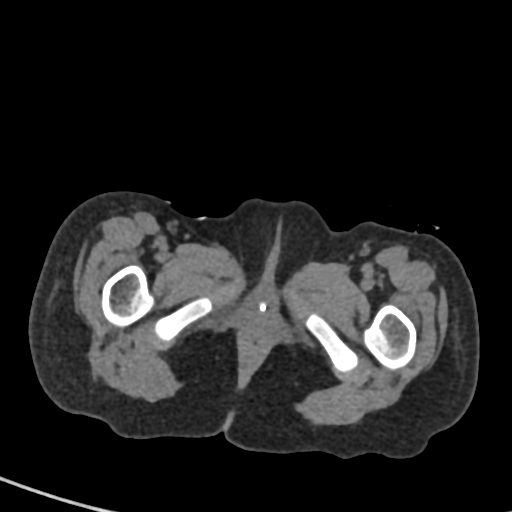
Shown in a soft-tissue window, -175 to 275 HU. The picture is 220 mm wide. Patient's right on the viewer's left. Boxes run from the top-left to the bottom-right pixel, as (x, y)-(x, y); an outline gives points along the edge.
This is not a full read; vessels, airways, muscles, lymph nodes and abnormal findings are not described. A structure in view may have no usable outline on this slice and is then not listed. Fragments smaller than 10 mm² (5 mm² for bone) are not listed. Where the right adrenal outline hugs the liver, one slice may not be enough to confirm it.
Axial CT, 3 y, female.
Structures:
Right proximal femur: (101, 265)-(154, 327). Left proximal femur at outline (385, 304) (398, 308) (413, 324) (416, 331) (416, 344) (413, 356) (405, 365) (397, 369) (389, 369) (381, 364) (367, 348) (363, 339) (364, 330) (370, 327) (376, 313). Other bones: outline (203, 298) (209, 300) (211, 304) (211, 308) (207, 312) (190, 321) (168, 340) (163, 339) (158, 335) (156, 332) (156, 324) (159, 320); outline (313, 314) (322, 319) (337, 337) (354, 353) (357, 359) (357, 363) (351, 369) (342, 371) (334, 365) (325, 347) (306, 324) (309, 317). Skin surface: outline (116, 191) (155, 196) (186, 213) (202, 216) (221, 214) (257, 199) (295, 201) (311, 207) (339, 227) (377, 223) (438, 239) (461, 263) (477, 309) (479, 365) (475, 389) (467, 408) (422, 450) (405, 458) (377, 455) (337, 457) (313, 452) (265, 453) (244, 449) (216, 437) (136, 439) (63, 409) (46, 393) (34, 368) (29, 343) (30, 307) (46, 254) (61, 224) (85, 201).